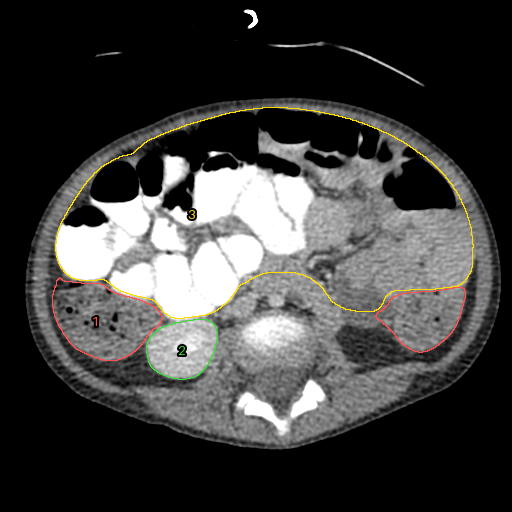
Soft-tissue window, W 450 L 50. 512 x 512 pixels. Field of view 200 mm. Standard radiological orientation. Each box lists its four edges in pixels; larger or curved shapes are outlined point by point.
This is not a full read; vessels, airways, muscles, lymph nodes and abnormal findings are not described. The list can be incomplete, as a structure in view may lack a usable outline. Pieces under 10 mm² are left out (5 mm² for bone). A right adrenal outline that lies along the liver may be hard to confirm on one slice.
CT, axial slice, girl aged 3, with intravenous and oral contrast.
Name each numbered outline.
1: large intestine
2: right kidney
3: small intestine
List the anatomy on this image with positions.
Small intestine: outline (262, 107) (299, 108) (350, 118) (394, 136) (431, 161) (456, 190) (471, 227) (472, 267) (465, 281) (451, 287) (395, 290) (385, 297) (378, 309) (355, 311) (332, 302) (309, 277) (294, 272) (267, 272) (241, 284) (225, 304) (211, 313) (174, 318) (164, 313) (151, 299) (120, 291) (103, 279) (79, 280) (63, 271) (55, 251) (58, 228) (83, 185) (101, 166) (132, 153) (151, 138) (186, 124)
Large intestine: outline (59, 277) (65, 281) (100, 283) (118, 294) (142, 300) (160, 312) (161, 321) (142, 344) (125, 357) (103, 360) (86, 354) (68, 341) (54, 316) (52, 294); outline (453, 287) (462, 287) (465, 290) (458, 321) (443, 341) (427, 351) (418, 352) (403, 345) (375, 316) (393, 296) (398, 294)
Right kidney: outline (193, 319) (207, 319) (214, 324) (217, 331) (215, 348) (206, 367) (198, 375) (185, 379) (168, 377) (154, 370) (148, 362) (146, 353) (146, 345) (150, 336) (168, 324)
Bones: outline (246, 393) (251, 394) (255, 399) (266, 403) (271, 408) (273, 414) (284, 423) (286, 430) (283, 434) (280, 434) (278, 432) (279, 430) (270, 420) (260, 415) (246, 414) (242, 407) (238, 407) (237, 404) (240, 398); outline (279, 315) (283, 317) (284, 316) (292, 322) (295, 322) (302, 326) (302, 331) (299, 331) (296, 335) (292, 335) (290, 337) (292, 339) (282, 335) (279, 339) (283, 343) (275, 346) (264, 344) (264, 349) (259, 349) (259, 344) (254, 346) (247, 341) (243, 334) (243, 331) (249, 325) (262, 318) (277, 317); left=291, top=381, right=324, bottom=416
Skin surface: outline (288, 98) (346, 104) (398, 122) (432, 144) (469, 181) (489, 217) (501, 268) (497, 313) (477, 358) (452, 384) (416, 403) (334, 437) (287, 449) (254, 449) (192, 437) (129, 417) (71, 389) (48, 366) (36, 346) (24, 293) (32, 239) (58, 189) (95, 154) (131, 132) (159, 120) (221, 102)